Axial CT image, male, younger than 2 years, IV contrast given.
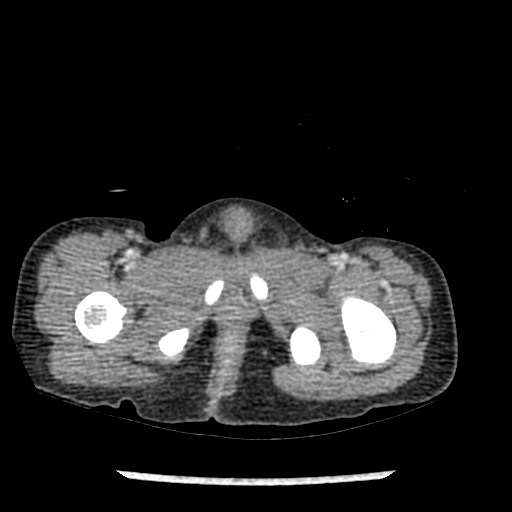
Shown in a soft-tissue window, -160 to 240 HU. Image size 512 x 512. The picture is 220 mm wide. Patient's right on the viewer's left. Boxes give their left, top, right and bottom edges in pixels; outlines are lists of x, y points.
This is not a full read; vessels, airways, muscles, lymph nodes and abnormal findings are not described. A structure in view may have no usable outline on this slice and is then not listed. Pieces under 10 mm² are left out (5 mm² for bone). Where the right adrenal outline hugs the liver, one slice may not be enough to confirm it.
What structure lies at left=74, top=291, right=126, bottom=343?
Right proximal femur.
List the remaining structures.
Left proximal femur: outline (349, 298) (364, 300) (376, 305) (385, 313) (393, 325) (396, 333) (395, 346) (391, 355) (385, 360) (368, 362) (353, 358) (342, 321) (342, 303); 5.0 cm²
Other bones: left=158, top=330, right=186, bottom=356; left=207, top=280, right=223, bottom=301; left=250, top=275, right=267, bottom=299; left=290, top=327, right=320, bottom=364
Skin surface: outline (225, 198) (250, 199) (275, 207) (327, 239) (388, 238) (413, 245) (428, 254) (447, 282) (456, 325) (456, 365) (444, 391) (422, 404) (385, 408) (349, 419) (294, 427) (161, 423) (123, 407) (84, 407) (45, 393) (30, 375) (13, 330) (20, 269) (37, 238) (60, 222) (85, 216) (126, 218) (154, 234) (163, 234) (196, 209)